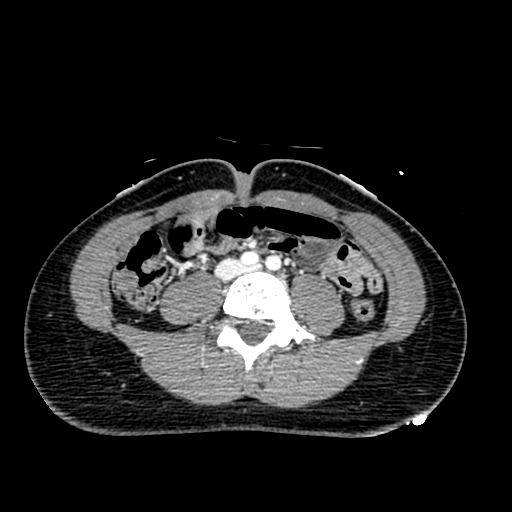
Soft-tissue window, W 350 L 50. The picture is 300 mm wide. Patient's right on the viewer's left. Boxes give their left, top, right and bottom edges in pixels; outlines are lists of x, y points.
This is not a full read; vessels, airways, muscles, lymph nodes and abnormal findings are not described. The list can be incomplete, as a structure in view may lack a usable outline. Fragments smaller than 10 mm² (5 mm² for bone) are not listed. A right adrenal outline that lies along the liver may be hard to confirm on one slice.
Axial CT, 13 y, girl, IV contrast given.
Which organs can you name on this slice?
Small intestine and large intestine.
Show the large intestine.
Outline (149, 229) (156, 231) (161, 237) (162, 249) (169, 261) (169, 271) (156, 308) (149, 313) (143, 313) (122, 304) (114, 297) (110, 288) (110, 278) (133, 238) (140, 232); left=349, top=298, right=375, bottom=323.
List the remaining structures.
- Small intestine: outline (236, 204) (280, 206) (341, 224) (351, 232) (381, 272) (385, 281) (383, 290) (371, 294) (367, 277) (361, 275) (363, 292) (354, 296) (330, 278) (302, 268) (289, 252) (260, 254) (258, 249) (283, 237) (270, 228) (254, 233) (247, 241) (239, 241) (245, 249) (222, 255) (205, 249) (192, 257) (177, 259) (164, 250) (162, 235) (155, 227) (167, 218) (183, 212) with a hole (209, 229) (222, 236) (218, 246) (203, 242)
- Skeleton: outline (255, 271) (268, 273) (282, 281) (293, 318) (300, 327) (314, 337) (304, 338) (298, 343) (291, 338) (285, 346) (272, 344) (256, 357) (247, 370) (243, 357) (232, 347) (219, 345) (217, 338) (227, 326) (235, 330) (247, 345) (255, 346) (275, 327) (272, 319) (233, 316) (223, 309) (230, 286) (236, 280)
- Outer skin contour: outline (197, 158) (220, 158) (243, 171) (271, 158) (312, 162) (346, 176) (373, 193) (430, 242) (459, 289) (467, 319) (467, 346) (453, 386) (428, 415) (387, 433) (361, 438) (255, 430) (113, 437) (81, 431) (63, 421) (50, 408) (28, 372) (23, 347) (26, 304) (40, 267) (66, 234) (119, 192) (169, 166)